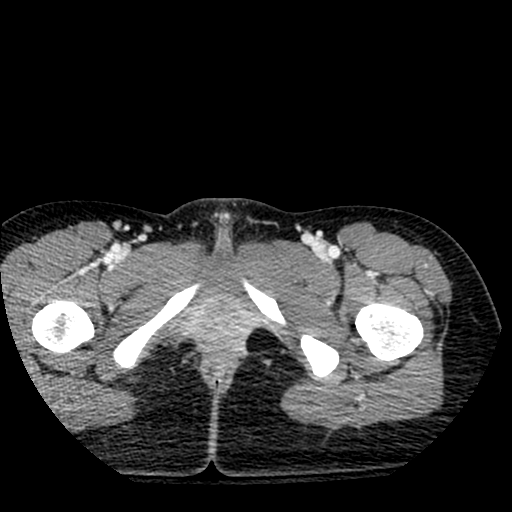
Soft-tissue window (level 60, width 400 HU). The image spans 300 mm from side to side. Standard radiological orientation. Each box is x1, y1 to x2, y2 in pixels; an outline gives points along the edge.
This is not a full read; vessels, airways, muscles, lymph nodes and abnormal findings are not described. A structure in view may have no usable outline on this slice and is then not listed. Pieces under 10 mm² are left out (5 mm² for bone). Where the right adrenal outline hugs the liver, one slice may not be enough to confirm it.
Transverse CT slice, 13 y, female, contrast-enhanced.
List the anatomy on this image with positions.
Right proximal femur at outline [64, 300, 75, 303, 87, 314, 93, 325, 93, 334, 89, 340, 73, 349, 65, 353, 58, 353, 41, 345, 34, 338, 31, 326, 35, 314, 44, 306]. The left proximal femur is at outline [374, 303, 399, 308, 418, 319, 421, 325, 422, 337, 411, 352, 391, 361, 380, 359, 371, 352, 356, 329, 355, 319, 361, 308]. Other bones at outline [196, 284, 198, 285, 195, 292, 184, 308, 151, 335, 132, 366, 122, 367, 114, 359, 113, 355, 119, 344, 139, 327, 153, 318, 173, 295]; outline [244, 281, 246, 281, 256, 289, 275, 300, 285, 322, 283, 324, 268, 318, 261, 312, 249, 296, 244, 286]; outline [305, 334, 310, 335, 313, 338, 333, 348, 338, 354, 337, 365, 326, 377, 318, 377, 314, 374, 311, 369, 311, 366, 300, 344, 301, 338]. Skin surface: outline [209, 197, 250, 198, 293, 212, 346, 205, 396, 208, 417, 214, 441, 227, 469, 255, 497, 311, 501, 326, 499, 334, 467, 400, 445, 428, 406, 463, 380, 477, 341, 480, 224, 485, 219, 482, 218, 473, 209, 468, 201, 475, 199, 483, 141, 483, 97, 457, 49, 407, 20, 356, 4, 304, 0, 282, 0, 239, 4, 221, 32, 206, 58, 200, 97, 200, 166, 213, 185, 202].